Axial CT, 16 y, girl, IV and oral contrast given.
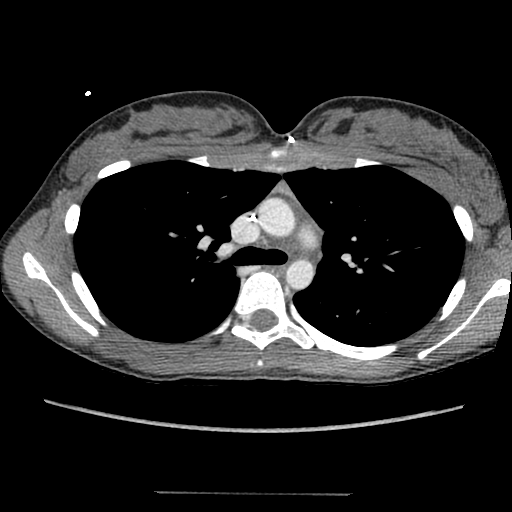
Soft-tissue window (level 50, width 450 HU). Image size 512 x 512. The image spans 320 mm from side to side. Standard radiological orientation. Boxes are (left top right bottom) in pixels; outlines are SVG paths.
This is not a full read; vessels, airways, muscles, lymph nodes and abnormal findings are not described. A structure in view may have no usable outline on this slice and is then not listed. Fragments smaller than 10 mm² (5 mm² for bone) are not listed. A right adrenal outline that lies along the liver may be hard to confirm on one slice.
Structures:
- Right breast: outline M190 91L222 92L244 100L261 116L265 125L264 136L256 143L243 145L121 147L100 154L72 183L58 180L55 172L58 160L93 124L134 102Z
- Right lung: outline M172 160L214 170L262 172L271 176V188L250 209L228 224L229 239L210 250L215 258L208 261L213 264L226 262L233 267L239 281L235 300L227 314L214 327L192 339L158 341L129 333L100 308L78 265L74 236L82 205L101 180L137 166Z with a hole M197 223L214 238L207 252L195 249L202 235L195 229Z with a hole M169 231L186 238H171L167 234Z
- Spinal canal: outline M259 309H267L272 312L274 316L273 325L266 330H257L250 323V318L252 314Z
- Esophagus: (265 266 285 277)
- Left lung: outline M365 166L392 168L432 190L447 203L463 237L459 272L443 303L418 329L400 339L377 345H353L340 341L307 321L295 305V295L312 283L324 257L322 245L326 231L285 179L289 172L311 168L352 170Z with a hole M402 248V252L384 257L386 253Z with a hole M344 251L352 254L364 268V274H357L340 260L339 256Z with a hole M381 260L395 271L384 269L379 264Z
- Left breast: outline M351 96L383 98L420 106L450 119L472 134L488 151L501 176L506 197L503 219L493 226L482 225L459 181L435 163L379 149L313 142L297 134L299 124L315 107L332 99Z
- Skeleton: outline M27 252L30 253L43 268L51 284L60 292L70 308L80 318L96 329V335H92L69 315L62 305L55 291L46 282L38 278H31L28 276L23 264V257L24 254Z; outline M73 204L78 206L79 216L75 230L69 233L66 231L65 228V216L67 211Z; outline M74 272L78 274L83 280L97 306L98 313L103 320L104 324L99 322L88 311L77 294L72 282V273Z; outline M122 160H126L129 162L130 164L127 168L104 177H98L100 170L110 164Z; (190 156 208 165); (215 321 229 333); outline M262 271L277 280L283 295L285 313L298 327L304 328L292 315L291 306L308 324L342 344L364 348L383 346H395V348L379 358L359 360L321 349L315 343L306 349L286 336L277 338L260 349L249 340L235 335L231 331L235 325H246L248 330L264 332L278 323V317L267 308H258L248 317L235 309L243 283L252 274Z; (355 158 377 166); outline M501 278H504L509 281V290L505 295L494 296L486 300L480 306L469 322L457 334L430 351L422 358L418 357V354L420 352L435 346L460 326L470 316L495 281Z; outline M460 280H464L465 282V287L462 296L450 313L443 319H440L443 313V307L452 289Z; outline M456 206L463 208L470 218L473 231L470 240L466 238L456 220L454 215V208Z
- Outer skin contour: outline M188 90H212L237 96L279 131L291 129L312 109L333 98L377 96L429 108L470 132L498 166L510 213V299L491 349L461 365L387 385L233 379L152 382L105 369L62 347L35 328L1 292V233L27 205L63 152L88 126L136 100Z